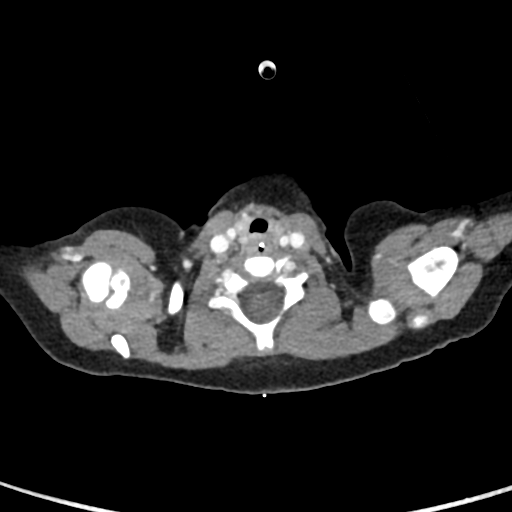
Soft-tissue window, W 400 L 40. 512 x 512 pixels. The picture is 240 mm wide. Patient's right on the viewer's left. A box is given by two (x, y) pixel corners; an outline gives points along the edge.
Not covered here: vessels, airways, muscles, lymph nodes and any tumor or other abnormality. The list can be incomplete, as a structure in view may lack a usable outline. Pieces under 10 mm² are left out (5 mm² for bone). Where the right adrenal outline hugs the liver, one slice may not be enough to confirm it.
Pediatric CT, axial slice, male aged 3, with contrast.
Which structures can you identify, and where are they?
Spinal canal: outline (258, 282) (267, 282) (274, 285) (278, 288) (281, 296) (279, 306) (275, 313) (268, 319) (262, 321) (256, 321) (249, 317) (245, 313) (241, 305) (241, 296) (244, 290) (250, 285)
Esophagus: (246, 239)-(272, 255)
Bones: outline (98, 262) (103, 262) (110, 267) (111, 278) (119, 271) (122, 271) (129, 279) (129, 287) (126, 291) (126, 296) (121, 304) (116, 308) (110, 308) (106, 305) (107, 300) (115, 292) (111, 286) (108, 287) (107, 295) (102, 300) (97, 302) (90, 299) (84, 287) (83, 276) (85, 272) (92, 265); (111, 334)-(129, 357); (169, 284)-(182, 313); outline (218, 296) (224, 296) (232, 299) (237, 304) (244, 316) (252, 323) (259, 325) (266, 324) (278, 318) (271, 333) (271, 347) (265, 346) (262, 349) (260, 349) (258, 347) (257, 338) (255, 334) (235, 318) (232, 310) (229, 307) (211, 306) (209, 304) (210, 301); (223, 271)-(246, 296); outline (257, 256) (268, 257) (274, 263) (278, 260) (287, 258) (287, 261) (290, 264) (290, 266) (288, 268) (284, 264) (278, 271) (274, 266) (271, 271) (266, 275) (255, 276) (246, 269) (244, 264) (248, 258); outline (302, 273) (305, 273) (307, 275) (307, 277) (301, 283) (303, 295) (301, 298) (285, 309) (284, 304) (287, 290) (282, 283) (276, 280) (280, 276) (284, 278) (294, 278); outline (377, 300) (387, 301) (393, 309) (393, 317) (385, 323) (379, 323) (375, 321) (369, 313) (371, 303); outline (439, 247) (448, 247) (451, 249) (456, 255) (457, 263) (451, 277) (433, 296) (414, 282) (408, 266) (424, 254)
Skin surface: outline (269, 172) (285, 174) (293, 179) (335, 234) (355, 210) (375, 201) (428, 210) (510, 191) (510, 294) (480, 330) (431, 353) (343, 383) (273, 394) (244, 394) (79, 371) (47, 354) (14, 312) (1, 301) (1, 244) (49, 240) (108, 210) (125, 206) (148, 207) (178, 220) (192, 222) (200, 219) (232, 187)